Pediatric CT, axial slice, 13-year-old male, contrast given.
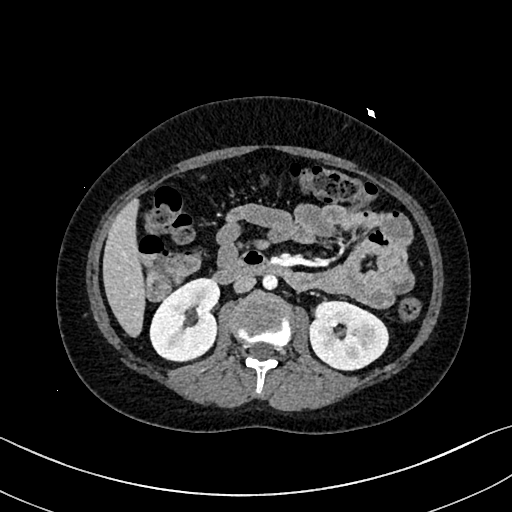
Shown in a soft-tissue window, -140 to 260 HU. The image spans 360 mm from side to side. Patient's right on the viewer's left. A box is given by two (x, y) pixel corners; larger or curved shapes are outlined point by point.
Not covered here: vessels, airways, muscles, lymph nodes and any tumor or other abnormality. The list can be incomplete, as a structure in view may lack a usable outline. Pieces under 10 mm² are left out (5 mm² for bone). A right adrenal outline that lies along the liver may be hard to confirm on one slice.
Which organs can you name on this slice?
Vertebral canal, liver, duodenum, small bowel, large bowel, right kidney and left kidney.
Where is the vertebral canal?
At (251, 342)-(272, 359).
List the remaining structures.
Liver: outline (134, 199) (138, 200) (134, 231) (144, 283) (144, 304) (142, 327) (136, 336) (131, 337) (121, 325) (108, 299) (103, 279) (103, 261) (106, 240) (112, 223) (118, 213)
Duodenum: outline (247, 249) (258, 250) (270, 262) (287, 268) (292, 272) (291, 278) (287, 281) (276, 273) (261, 273) (247, 274) (228, 283) (219, 283) (212, 277) (216, 272) (230, 268)
Small bowel: outline (248, 203) (292, 215) (300, 203) (320, 208) (366, 205) (378, 213) (399, 210) (411, 225) (412, 238) (407, 245) (406, 257) (409, 271) (414, 276) (413, 288) (399, 294) (389, 307) (376, 309) (343, 293) (327, 293) (322, 289) (299, 291) (292, 287) (289, 282) (295, 272) (315, 274) (332, 270) (360, 245) (364, 229) (348, 229) (339, 224) (335, 225) (334, 235) (319, 235) (313, 243) (287, 239) (259, 249) (254, 240) (264, 239) (270, 230) (239, 220) (241, 233) (235, 240) (238, 255) (231, 265) (219, 269) (217, 255) (220, 246) (216, 234) (227, 221) (230, 209)
Large bowel: outline (163, 185) (176, 188) (180, 192) (181, 208) (192, 216) (196, 235) (191, 242) (182, 246) (177, 245) (168, 233) (161, 236) (162, 241) (175, 251) (203, 246) (209, 259) (204, 260) (198, 270) (162, 300) (153, 302) (146, 297) (138, 240) (144, 233) (144, 212) (152, 207) (152, 194) (157, 186); outline (293, 161) (307, 168) (311, 165) (319, 165) (339, 170) (348, 176) (372, 181) (382, 189) (372, 203) (322, 203) (310, 195) (302, 193) (299, 185) (288, 177) (286, 168); (398, 297)-(422, 321)
Right kidney: outline (199, 278) (214, 281) (219, 289) (218, 299) (211, 309) (217, 328) (215, 339) (206, 351) (195, 358) (184, 361) (166, 359) (152, 345) (150, 339) (152, 319) (171, 294)
Left kidney: outline (330, 301) (351, 304) (374, 315) (383, 323) (388, 332) (388, 342) (377, 358) (357, 369) (338, 369) (327, 364) (316, 353) (310, 343) (310, 325) (316, 317) (318, 305)
Bone: outline (284, 319) (288, 323) (290, 333) (286, 343) (281, 346) (262, 340) (251, 342) (241, 337) (239, 334) (239, 331) (243, 330) (250, 338) (252, 338) (256, 335) (260, 335) (266, 332) (274, 333) (282, 328) (282, 322); outline (248, 357) (251, 357) (258, 361) (274, 359) (277, 362) (275, 367) (270, 368) (265, 372) (263, 377) (263, 384) (259, 392) (256, 390) (258, 377) (257, 372) (254, 368) (248, 367) (246, 365) (246, 359)
Body surface (skin): outline (248, 96) (310, 100) (366, 123) (421, 166) (440, 188) (459, 220) (467, 244) (471, 280) (467, 320) (459, 348) (431, 392) (414, 407) (389, 421) (338, 433) (294, 433) (267, 427) (212, 433) (168, 429) (129, 417) (103, 402) (81, 380) (68, 357) (56, 311) (56, 270) (64, 234) (86, 192) (121, 154) (159, 124) (202, 104)